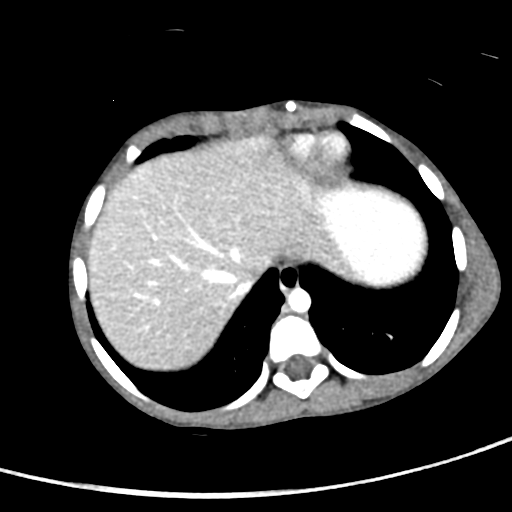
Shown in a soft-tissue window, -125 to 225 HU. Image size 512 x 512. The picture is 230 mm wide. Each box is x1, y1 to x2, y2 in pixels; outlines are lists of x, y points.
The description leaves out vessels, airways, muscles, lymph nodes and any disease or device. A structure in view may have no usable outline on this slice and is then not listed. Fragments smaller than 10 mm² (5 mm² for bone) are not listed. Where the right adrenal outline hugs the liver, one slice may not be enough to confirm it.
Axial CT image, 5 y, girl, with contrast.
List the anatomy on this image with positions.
Spinal canal: x1=286 y1=356 x2=310 y2=378
Right and left lungs: outline [341, 122, 393, 146, 417, 171, 447, 215, 458, 282, 453, 309, 432, 346, 420, 360, 404, 369, 388, 373, 364, 373, 352, 369, 340, 362, 318, 338, 308, 313, 312, 304, 310, 294, 297, 281, 290, 286, 280, 281, 278, 285, 283, 303, 269, 329, 267, 353, 259, 375, 248, 389, 227, 403, 199, 411, 176, 409, 144, 394, 98, 340, 92, 327, 92, 314, 109, 344, 126, 362, 145, 371, 178, 372, 196, 365, 213, 348, 237, 308, 269, 269, 280, 272, 314, 265, 345, 282, 372, 290, 399, 287, 420, 273, 429, 249, 428, 231, 420, 212, 402, 194, 354, 176, 352, 147, 338, 125]; outline [182, 136, 190, 136, 195, 139, 195, 142, 185, 149, 161, 152, 142, 161, 140, 160, 144, 151, 151, 145, 161, 140, 171, 140]; 54.2 cm²
Heart: outline [316, 130, 337, 132, 347, 142, 348, 147, 343, 167, 338, 176, 328, 183, 318, 183, 309, 178, 296, 166, 281, 146, 282, 140, 290, 134]; 5.4 cm²
Esophagus: x1=280 y1=264 x2=298 y2=289
Liver: outline [256, 136, 271, 140, 262, 152, 264, 163, 291, 190, 355, 280, 308, 259, 277, 256, 244, 293, 212, 343, 195, 362, 176, 370, 151, 370, 132, 363, 108, 339, 91, 296, 90, 247, 104, 206, 122, 181, 148, 162]; 71.7 cm²
Stomach: outline [269, 145, 281, 150, 305, 177, 316, 184, 369, 186, 394, 194, 408, 203, 421, 221, 426, 240, 423, 259, 416, 272, 390, 286, 369, 285, 356, 278, 294, 191, 266, 163, 264, 153]; 20.2 cm²
Bones: x1=73 y1=258 x2=87 y2=298; x1=85 y1=186 x2=104 y2=226; outline [93, 338, 98, 342, 113, 362, 131, 382, 136, 390, 146, 399, 139, 397, 127, 390, 111, 375, 105, 368, 93, 348, 91, 342]; x1=127 y1=146 x2=139 y2=161; outline [264, 363, 267, 365, 268, 373, 263, 387, 250, 400, 244, 404, 235, 408, 227, 409, 226, 408, 229, 405, 246, 393, 254, 385, 262, 374]; x1=270 y1=316 x2=320 y2=361; outline [318, 364, 321, 364, 326, 367, 328, 372, 327, 375, 310, 392, 309, 395, 304, 398, 301, 398, 274, 383, 273, 377, 278, 372, 281, 372, 287, 376, 292, 382, 302, 379, 307, 380, 311, 377, 313, 369]; outline [330, 355, 340, 364, 360, 374, 362, 377, 353, 378, 344, 375, 338, 371, 330, 362]; outline [355, 114, 381, 129, 388, 136, 389, 141, 361, 127, 353, 125, 350, 122]; x1=419 y1=165 x2=443 y2=198; outline [455, 310, 458, 311, 458, 320, 450, 340, 443, 351, 432, 362, 427, 365, 423, 365, 422, 363, 424, 359, 441, 335]; x1=452 y1=227 x2=466 y2=269
Skin surface: outline [281, 100, 326, 102, 352, 108, 415, 147, 444, 177, 487, 241, 499, 271, 497, 303, 479, 331, 445, 365, 415, 388, 379, 407, 338, 417, 297, 419, 245, 431, 171, 423, 137, 406, 114, 388, 94, 365, 80, 339, 68, 287, 69, 252, 78, 214, 90, 188, 118, 149, 152, 122, 181, 112, 232, 110]